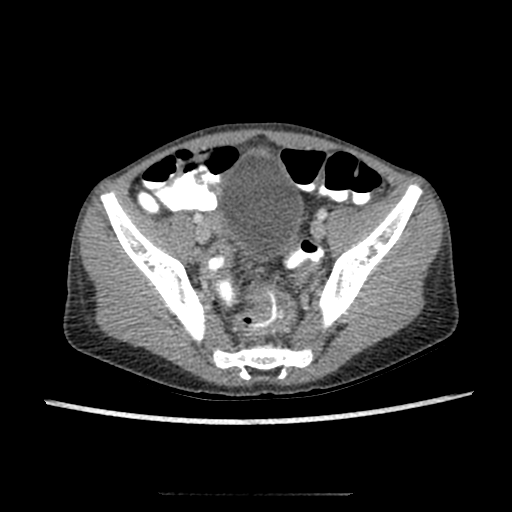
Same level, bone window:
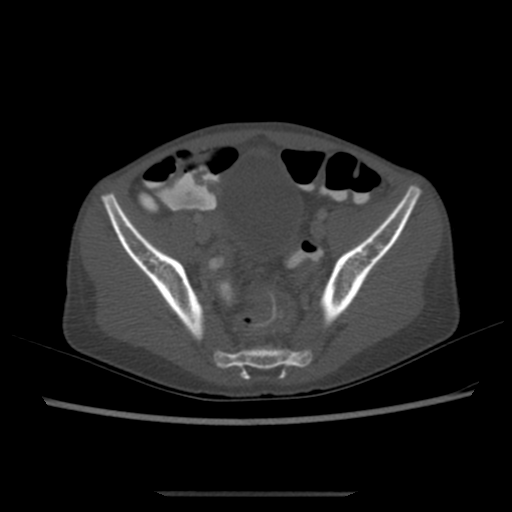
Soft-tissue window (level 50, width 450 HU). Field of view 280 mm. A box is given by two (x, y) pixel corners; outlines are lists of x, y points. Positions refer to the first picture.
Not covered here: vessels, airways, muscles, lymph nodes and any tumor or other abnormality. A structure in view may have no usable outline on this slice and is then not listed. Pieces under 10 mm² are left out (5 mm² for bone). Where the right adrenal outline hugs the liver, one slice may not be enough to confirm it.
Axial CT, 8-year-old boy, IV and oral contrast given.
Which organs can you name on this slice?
Large intestine, urinary bladder and rectum.
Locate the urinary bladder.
Outline (251, 150) (276, 158) (299, 196) (297, 225) (286, 243) (271, 253) (243, 247) (222, 212) (221, 179) (240, 157).
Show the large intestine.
Outline (224, 144) (234, 144) (238, 148) (238, 155) (217, 181) (216, 205) (212, 210) (182, 209) (150, 213) (134, 197) (134, 184) (148, 166) (182, 150) (201, 151); (201, 242)-(235, 307); outline (285, 148) (336, 149) (349, 152) (382, 174) (387, 183) (386, 189) (376, 200) (363, 206) (311, 196) (300, 187) (288, 171) (281, 154); (282, 236)-(324, 277).
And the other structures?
- Rectum: outline (255, 285) (275, 286) (283, 290) (291, 298) (296, 316) (286, 334) (271, 338) (248, 338) (234, 328) (232, 316) (236, 301) (247, 288)
- Bones: outline (111, 192) (139, 232) (184, 267) (190, 285) (203, 307) (204, 329) (200, 339) (196, 339) (177, 315) (167, 307) (155, 286) (122, 247) (101, 200) (102, 195); outline (259, 347) (287, 349) (292, 351) (302, 351) (307, 349) (312, 355) (310, 362) (303, 367) (286, 366) (281, 364) (270, 368) (258, 368) (244, 365) (242, 367) (250, 377) (249, 379) (244, 379) (240, 376) (239, 374) (242, 370) (240, 367) (231, 366) (222, 368) (218, 367) (214, 361) (214, 352) (217, 349) (223, 352) (235, 353) (241, 350) (250, 350); (277, 369)-(286, 381); outline (410, 185) (417, 186) (421, 192) (401, 234) (370, 271) (357, 295) (345, 310) (346, 313) (341, 313) (327, 324) (320, 298) (336, 260) (353, 245) (364, 240) (386, 218)
- Skin surface: outline (254, 122) (294, 124) (321, 132) (354, 149) (414, 172) (432, 186) (449, 223) (458, 304) (457, 322) (445, 339) (390, 367) (344, 385) (291, 395) (242, 398) (168, 387) (90, 357) (69, 342) (64, 330) (68, 256) (76, 219) (91, 190) (117, 170) (196, 131) (224, 124)